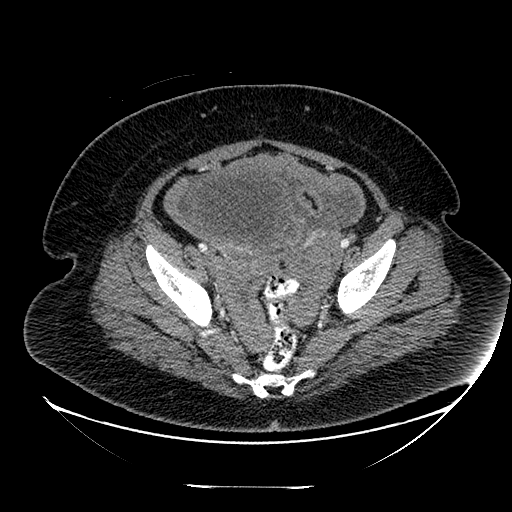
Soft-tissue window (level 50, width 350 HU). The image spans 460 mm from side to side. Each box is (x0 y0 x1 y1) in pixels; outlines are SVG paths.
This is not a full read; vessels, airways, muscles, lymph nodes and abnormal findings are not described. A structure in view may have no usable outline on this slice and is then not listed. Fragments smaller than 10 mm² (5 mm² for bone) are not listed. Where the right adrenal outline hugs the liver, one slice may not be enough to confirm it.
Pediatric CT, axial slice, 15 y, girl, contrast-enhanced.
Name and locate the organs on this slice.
Bladder: outline M241 166L264 168L277 176L286 188V231L277 243L265 249L247 248L193 220L190 195L198 180L219 170Z; area 52.2 cm². Large bowel: (263 264 300 324); area 11.9 cm². Rectum: (263 326 296 372); area 8.7 cm². Bone at outline M149 245L174 268L205 290L210 300L212 310L207 325H200L189 318L158 284L146 257V248Z; outline M308 370L313 372V374L299 379L295 383L293 390L289 395H286L282 392L284 389V386L282 384H277L276 381H271L263 386V388L268 394L265 397H260L254 392L252 386L249 383L244 381L238 382L233 377L234 374H237L247 380L255 381L259 376L262 375H279L283 376V380L287 384H289L293 381L295 376H299Z; outline M389 239L394 241L395 250L384 279L374 295L365 304L357 310L346 313L338 302V289L341 280L350 271L377 252Z. Body surface (skin): outline M279 83L328 88L368 102L415 132L443 164L459 195V207L450 218V225L493 258L511 280L495 347L477 379L466 389L435 395L346 429L297 437L260 438L301 434H217L245 438L183 431L137 417L85 393L33 359L23 338L28 307L44 287L69 268L66 261L55 259L45 251L43 228L63 178L84 148L109 126L150 104L217 86Z.